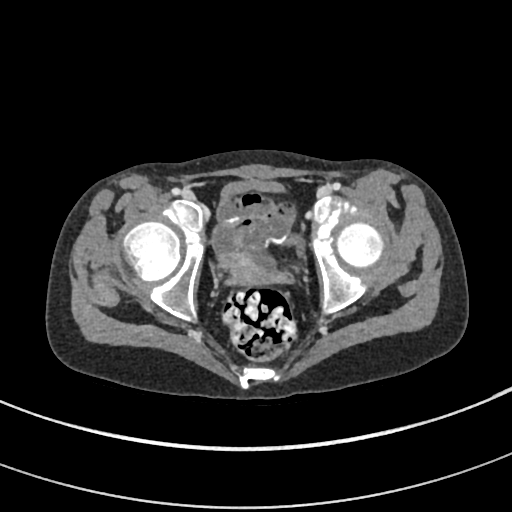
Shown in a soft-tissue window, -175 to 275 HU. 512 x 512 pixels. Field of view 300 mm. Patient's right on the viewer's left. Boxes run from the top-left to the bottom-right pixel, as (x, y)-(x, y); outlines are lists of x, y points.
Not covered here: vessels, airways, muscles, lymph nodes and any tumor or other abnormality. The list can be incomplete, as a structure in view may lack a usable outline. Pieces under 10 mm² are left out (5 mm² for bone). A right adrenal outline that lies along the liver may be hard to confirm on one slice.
Transverse CT slice, 10 y, female, contrast given.
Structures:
Upper right femur: (124, 222)-(178, 280). Small bowel: outline (250, 192) (259, 192) (276, 204) (290, 201) (296, 209) (291, 231) (304, 237) (305, 253) (298, 257) (293, 245) (283, 248) (270, 243) (268, 248) (277, 264) (276, 273) (260, 267) (244, 251) (223, 253) (216, 257) (212, 245) (216, 209). The uterus with cervix is at outline (237, 253) (243, 253) (247, 255) (263, 271) (275, 274) (277, 276) (277, 279) (272, 283) (235, 283) (232, 279) (231, 270) (227, 266) (223, 265) (220, 260) (224, 255). Rectum: outline (257, 286) (270, 287) (285, 295) (296, 326) (296, 337) (289, 348) (266, 362) (251, 361) (235, 347) (230, 338) (230, 328) (223, 323) (221, 315) (228, 295) (242, 288). Upper left femur at (337, 223)-(381, 266). The remaining bones are at outline (178, 200) (190, 201) (201, 209) (201, 227) (198, 236) (202, 253) (193, 282) (192, 301) (196, 315) (193, 321) (174, 315) (157, 304) (151, 297) (152, 291) (156, 287) (167, 282) (179, 271) (186, 256) (187, 243) (184, 231) (164, 213); outline (247, 368) (266, 368) (271, 370) (274, 373) (275, 377) (270, 377) (266, 379) (251, 378) (247, 381) (247, 385) (244, 387) (240, 382) (240, 378); outline (325, 196) (328, 196) (331, 200) (329, 204) (331, 211) (338, 207) (340, 209) (337, 222) (329, 232) (333, 255) (338, 265) (351, 276) (358, 278) (364, 287) (364, 291) (358, 298) (332, 312) (325, 311) (323, 307) (324, 283) (314, 250) (314, 241) (320, 227) (314, 216) (314, 207). Body surface (skin) at outline (234, 150) (283, 150) (329, 161) (373, 158) (391, 162) (418, 176) (443, 203) (461, 249) (469, 313) (460, 339) (440, 357) (402, 375) (326, 393) (267, 401) (153, 393) (85, 375) (61, 361) (46, 333) (46, 288) (60, 231) (80, 197) (99, 180) (132, 166) (150, 162) (180, 163).